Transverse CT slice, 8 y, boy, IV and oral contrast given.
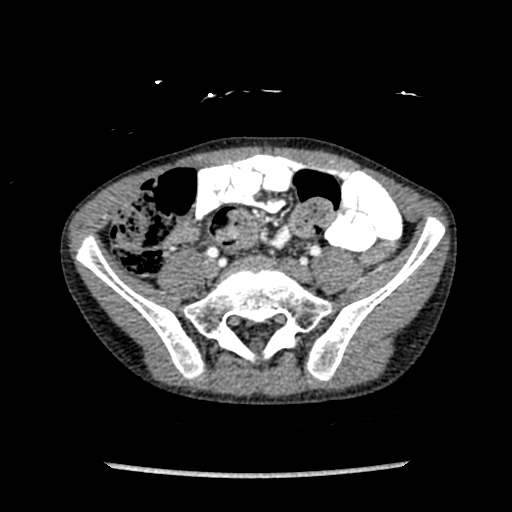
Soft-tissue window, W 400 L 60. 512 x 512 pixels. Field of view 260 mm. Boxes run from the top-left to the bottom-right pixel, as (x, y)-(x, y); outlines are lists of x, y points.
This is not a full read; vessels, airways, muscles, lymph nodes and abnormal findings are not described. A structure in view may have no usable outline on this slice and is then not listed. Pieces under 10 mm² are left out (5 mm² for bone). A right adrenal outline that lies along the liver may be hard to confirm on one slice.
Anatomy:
Large intestine at outline (178, 166) (193, 166) (197, 170) (193, 210) (193, 219) (197, 223) (222, 206) (236, 204) (248, 209) (255, 217) (257, 237) (250, 248) (239, 254) (210, 243) (182, 247) (163, 260) (152, 281) (142, 280) (114, 261) (109, 248) (110, 223) (117, 209) (141, 182); outline (303, 166) (327, 172) (337, 178) (341, 185) (342, 197) (339, 209) (324, 232) (314, 238) (299, 236) (294, 232) (289, 222) (294, 204) (292, 181) (295, 172); (361, 242)-(393, 265). Small intestine: outline (255, 155) (286, 159) (300, 164) (291, 171) (283, 211) (273, 214) (241, 201) (228, 201) (213, 207) (196, 220) (198, 171) (206, 166); (269, 224)-(291, 248); outline (357, 171) (366, 173) (383, 189) (397, 206) (401, 216) (401, 232) (398, 236) (380, 237) (361, 251) (331, 243) (326, 238) (327, 232) (340, 217) (343, 209) (343, 183). Skeleton at outline (89, 236) (93, 237) (105, 261) (125, 285) (145, 299) (169, 310) (175, 316) (200, 355) (203, 370) (198, 375) (191, 378) (186, 377) (174, 364) (163, 340) (143, 315) (76, 258) (78, 250); outline (268, 270) (282, 272) (307, 292) (330, 304) (331, 311) (312, 328) (294, 334) (292, 347) (283, 347) (264, 357) (268, 342) (288, 320) (281, 312) (260, 321) (236, 314) (226, 317) (225, 324) (254, 355) (253, 360) (221, 346) (215, 338) (200, 332) (186, 316) (184, 309) (187, 306) (205, 298) (232, 274) (249, 272) (257, 275); outline (428, 217) (435, 218) (444, 228) (439, 241) (422, 262) (360, 322) (331, 376) (326, 380) (315, 377) (307, 368) (307, 363) (317, 339) (327, 331) (344, 307) (370, 296) (398, 273) (417, 245). Outer skin contour: outline (233, 136) (301, 136) (331, 142) (423, 186) (448, 206) (457, 234) (456, 267) (449, 297) (423, 353) (390, 385) (352, 399) (312, 404) (234, 405) (190, 399) (154, 387) (129, 371) (103, 346) (82, 317) (67, 287) (60, 254) (64, 226) (74, 208) (93, 190) (126, 170) (196, 144).